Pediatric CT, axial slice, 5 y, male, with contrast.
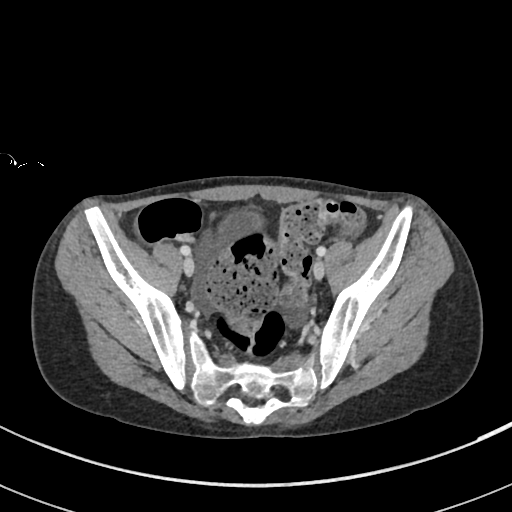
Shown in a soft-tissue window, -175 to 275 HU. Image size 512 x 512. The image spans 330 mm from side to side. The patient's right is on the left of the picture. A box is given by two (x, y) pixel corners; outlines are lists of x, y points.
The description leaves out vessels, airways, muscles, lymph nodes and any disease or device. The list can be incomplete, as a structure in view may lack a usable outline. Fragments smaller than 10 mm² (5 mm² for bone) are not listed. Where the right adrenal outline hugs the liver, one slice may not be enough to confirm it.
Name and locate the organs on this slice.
Large intestine: outline (167, 197) (189, 198) (200, 204) (203, 219) (200, 229) (193, 235) (196, 239) (195, 243) (181, 240) (165, 240) (150, 244) (138, 233) (135, 218) (140, 209) (155, 200); outline (313, 198) (349, 201) (363, 210) (365, 219) (351, 231) (341, 230) (334, 222) (328, 223) (320, 241) (308, 245) (313, 257) (311, 285) (303, 304) (271, 307) (246, 327) (231, 322) (205, 293) (205, 278) (212, 258) (252, 232) (277, 239) (282, 210). Urinary bladder: outline (244, 210) (260, 214) (265, 220) (264, 226) (261, 229) (244, 233) (228, 243) (220, 243) (218, 241) (217, 234) (221, 221) (229, 214). The rectum is at outline (273, 309) (278, 310) (282, 314) (286, 323) (286, 332) (275, 350) (267, 357) (254, 358) (238, 350) (218, 332) (215, 325) (216, 316) (221, 314) (231, 324) (242, 328) (249, 328) (265, 313). Skeleton at outline (93, 207) (100, 210) (132, 267) (146, 282) (167, 295) (173, 304) (180, 320) (183, 340) (184, 384) (181, 389) (174, 385) (166, 373) (139, 312) (107, 270) (85, 213); outline (192, 332) (201, 341) (212, 363) (219, 368) (235, 368) (248, 364) (266, 367) (274, 374) (282, 374) (302, 368) (308, 359) (313, 360) (315, 395) (307, 400) (305, 405) (279, 407) (259, 423) (244, 421) (234, 408) (227, 405) (228, 400) (237, 398) (248, 408) (261, 408) (271, 398) (289, 403) (293, 392) (288, 385) (273, 383) (266, 394) (253, 397) (247, 395) (242, 386) (235, 382) (217, 397) (201, 403) (196, 388) (192, 388) (192, 379) (196, 371) (190, 347); outline (406, 207) (411, 209) (411, 219) (397, 269) (370, 304) (334, 378) (322, 388) (321, 339) (335, 301) (343, 289) (364, 274) (379, 253) (395, 219). Outer skin contour at outline (214, 176) (290, 176) (364, 190) (403, 192) (423, 200) (459, 240) (479, 290) (483, 338) (477, 365) (466, 383) (444, 401) (399, 419) (353, 431) (289, 438) (231, 440) (173, 435) (96, 415) (61, 398) (46, 382) (38, 367) (30, 321) (34, 274) (42, 250) (55, 228) (74, 206) (90, 196) (124, 194).